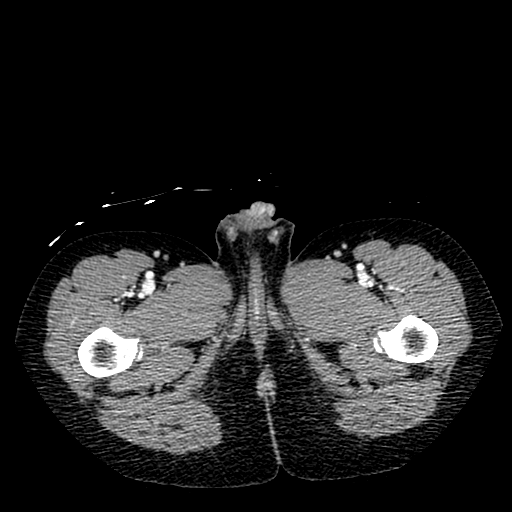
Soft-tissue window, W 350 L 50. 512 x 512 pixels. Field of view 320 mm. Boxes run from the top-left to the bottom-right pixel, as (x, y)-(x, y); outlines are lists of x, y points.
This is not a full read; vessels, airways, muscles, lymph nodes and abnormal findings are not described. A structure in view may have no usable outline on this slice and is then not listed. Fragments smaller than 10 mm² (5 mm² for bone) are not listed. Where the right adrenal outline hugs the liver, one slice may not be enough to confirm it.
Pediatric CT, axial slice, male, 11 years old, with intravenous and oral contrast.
On this slice:
| Label | Position |
|---|---|
| Gonads (testes) | (221, 217)-(240, 241); (267, 226)-(283, 245) |
| Right proximal femur | (77, 326)-(142, 378) |
| Left proximal femur | (373, 314)-(438, 363) |
| Skin surface | outline (255, 203) (267, 204) (289, 223) (293, 241) (298, 247) (334, 226) (371, 218) (409, 218) (444, 231) (473, 261) (497, 308) (499, 331) (491, 354) (477, 383) (442, 430) (412, 457) (389, 471) (331, 481) (309, 481) (280, 474) (265, 483) (228, 489) (157, 485) (134, 479) (82, 443) (53, 411) (33, 381) (16, 339) (26, 298) (54, 254) (78, 238) (114, 230) (146, 230) (170, 234) (209, 251) (214, 247) (220, 223) (227, 216) |